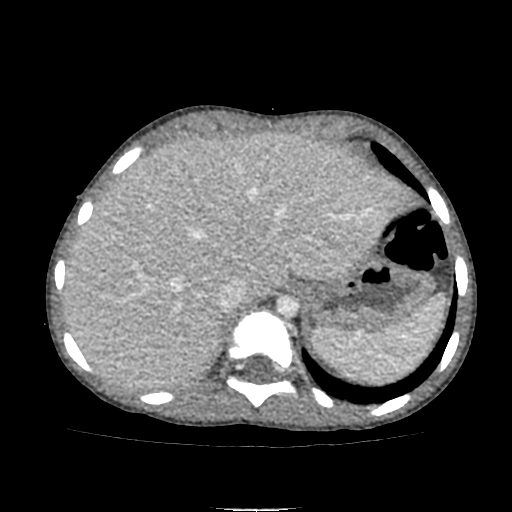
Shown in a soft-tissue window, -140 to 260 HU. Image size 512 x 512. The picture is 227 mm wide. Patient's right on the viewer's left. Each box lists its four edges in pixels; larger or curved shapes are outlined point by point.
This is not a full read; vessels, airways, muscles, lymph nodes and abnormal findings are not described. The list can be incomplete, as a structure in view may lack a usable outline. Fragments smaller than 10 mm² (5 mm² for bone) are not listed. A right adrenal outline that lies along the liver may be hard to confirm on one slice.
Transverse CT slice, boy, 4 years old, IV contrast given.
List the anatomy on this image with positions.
| Label | Position |
|---|---|
| Liver | outline (258, 133) (293, 134) (334, 146) (387, 175) (412, 192) (419, 201) (392, 214) (379, 230) (365, 257) (345, 275) (321, 279) (294, 272) (276, 289) (249, 297) (227, 312) (222, 319) (221, 339) (215, 355) (192, 379) (174, 386) (142, 387) (121, 383) (104, 375) (75, 343) (68, 328) (64, 303) (70, 255) (101, 199) (131, 166) (163, 146) (192, 139) (231, 138) |
| Spinal canal | left=242, top=355, right=274, bottom=383 |
| Esophagus | left=297, top=283, right=318, bottom=300 |
| Left lung | outline (453, 301) (455, 310) (453, 328) (439, 362) (416, 387) (396, 397) (379, 403) (353, 403) (345, 398) (335, 397) (327, 393) (314, 380) (304, 362) (303, 351) (324, 372) (353, 386) (379, 388) (395, 384) (416, 371) (436, 347) (446, 327); outline (374, 143) (380, 144) (388, 152) (390, 152) (411, 173) (413, 177) (422, 186) (425, 193) (425, 197) (422, 196) (412, 186) (403, 181) (397, 175) (389, 171) (379, 161) (378, 157) (372, 148) (372, 145) |
| Stomach | outline (369, 259) (427, 276) (434, 280) (435, 287) (401, 317) (380, 328) (361, 329) (316, 321) (310, 310) (320, 294) |
| Spleen | outline (438, 292) (447, 295) (430, 347) (410, 371) (393, 381) (371, 383) (346, 376) (329, 365) (314, 347) (311, 334) (317, 326) (357, 332) (381, 330) (400, 322) |
| Heart | left=342, top=139, right=374, bottom=160 |
| Large intestine | outline (415, 206) (424, 206) (433, 212) (443, 229) (448, 245) (447, 260) (430, 273) (391, 263) (379, 247) (380, 234) (389, 219) (398, 212) |
| Bones | left=57, top=261, right=66, bottom=289; outline (66, 333) (70, 334) (76, 346) (83, 355) (90, 370) (84, 369) (72, 355) (64, 338) (64, 334); left=78, top=203, right=92, bottom=224; left=113, top=147, right=140, bottom=173; left=141, top=391, right=172, bottom=404; outline (230, 378) (234, 378) (238, 381) (253, 383) (257, 385) (287, 381) (290, 383) (295, 391) (278, 392) (272, 394) (268, 396) (258, 406) (255, 406) (244, 394) (234, 389) (228, 384) (227, 381); left=229, top=311, right=292, bottom=368; left=312, top=388, right=332, bottom=407; left=371, top=395, right=409, bottom=415; left=428, top=190, right=449, bottom=224; left=440, top=332, right=458, bottom=370; left=455, top=257, right=467, bottom=295 |
| Skin surface | outline (200, 105) (270, 114) (314, 110) (354, 112) (392, 131) (425, 166) (453, 208) (469, 250) (475, 279) (475, 314) (469, 345) (451, 379) (427, 403) (401, 419) (364, 430) (302, 432) (253, 425) (187, 426) (114, 406) (89, 390) (67, 368) (52, 340) (45, 299) (50, 258) (66, 218) (90, 180) (129, 137) (165, 114) |